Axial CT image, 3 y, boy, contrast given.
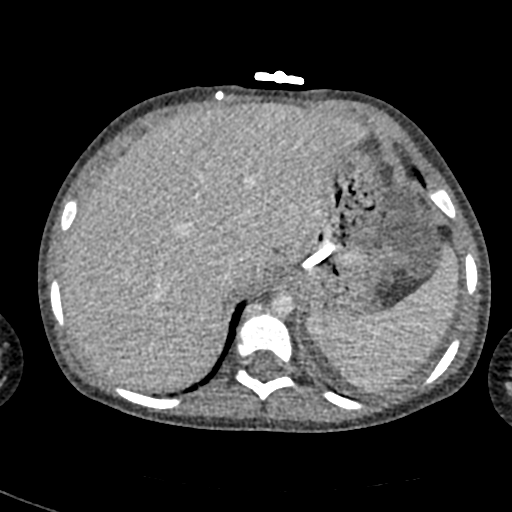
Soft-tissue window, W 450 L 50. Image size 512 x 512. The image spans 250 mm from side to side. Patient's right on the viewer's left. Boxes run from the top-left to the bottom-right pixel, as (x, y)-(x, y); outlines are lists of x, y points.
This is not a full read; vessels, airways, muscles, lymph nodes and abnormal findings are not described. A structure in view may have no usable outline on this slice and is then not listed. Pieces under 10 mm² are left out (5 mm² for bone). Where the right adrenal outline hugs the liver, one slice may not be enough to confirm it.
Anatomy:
Spinal canal at (248, 350)-(279, 378). Right lung: outline (240, 305) (242, 306) (242, 309) (240, 311) (237, 322) (233, 328) (234, 334) (230, 342) (227, 343) (229, 334) (231, 332) (232, 318). Liver at outline (246, 103) (275, 103) (326, 113) (360, 124) (368, 134) (336, 152) (327, 162) (315, 223) (308, 237) (295, 245) (275, 248) (256, 284) (234, 289) (226, 295) (221, 310) (219, 346) (208, 370) (189, 385) (166, 392) (137, 391) (118, 385) (84, 359) (66, 319) (62, 274) (66, 248) (76, 219) (103, 177) (142, 137) (188, 114). Spleen: outline (445, 242) (453, 249) (457, 260) (457, 291) (450, 319) (434, 349) (418, 368) (389, 385) (373, 390) (356, 387) (319, 347) (307, 328) (307, 318) (317, 313) (354, 316) (386, 310) (428, 280) (440, 262). Stomach: outline (345, 151) (368, 156) (379, 174) (381, 201) (377, 246) (381, 272) (366, 307) (353, 313) (336, 313) (312, 305) (299, 280) (280, 275) (279, 261) (284, 254) (302, 246) (312, 237) (328, 165) (337, 154). The large intestine is at outline (393, 183) (406, 184) (416, 191) (420, 203) (430, 213) (439, 236) (440, 255) (435, 267) (426, 275) (411, 276) (402, 267) (389, 271) (382, 260) (379, 230) (384, 217) (383, 192) (387, 185). Skeleton at (51, 283)-(62, 322); (62, 202)-(75, 228); outline (120, 389) (157, 399) (175, 400) (177, 403) (172, 407) (149, 407) (125, 398) (118, 392) (118, 390); outline (241, 371) (245, 372) (250, 377) (262, 383) (281, 377) (287, 377) (291, 381) (291, 384) (275, 389) (267, 396) (262, 398) (255, 391) (238, 380) (237, 376); (238, 314)-(291, 360); (326, 392)-(358, 409); outline (454, 342) (457, 343) (457, 350) (453, 358) (447, 367) (436, 378) (429, 381) (428, 379) (430, 375) (450, 345); (432, 190)-(454, 216); (466, 256)-(477, 291). Outer skin contour at (1, 319)-(23, 401); outline (222, 84) (296, 92) (322, 88) (359, 92) (386, 102) (421, 129) (461, 187) (483, 235) (491, 278) (489, 330) (495, 337) (510, 332) (511, 337) (510, 421) (494, 406) (486, 381) (480, 374) (444, 399) (398, 419) (370, 427) (325, 433) (222, 431) (159, 423) (96, 401) (68, 380) (50, 348) (38, 301) (38, 256) (42, 234) (64, 179) (88, 145) (129, 108) (174, 90).